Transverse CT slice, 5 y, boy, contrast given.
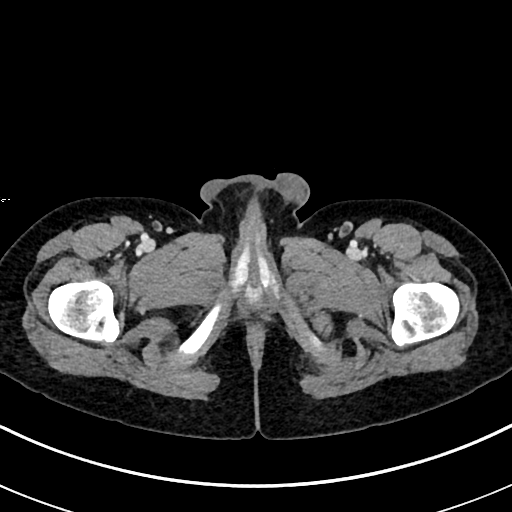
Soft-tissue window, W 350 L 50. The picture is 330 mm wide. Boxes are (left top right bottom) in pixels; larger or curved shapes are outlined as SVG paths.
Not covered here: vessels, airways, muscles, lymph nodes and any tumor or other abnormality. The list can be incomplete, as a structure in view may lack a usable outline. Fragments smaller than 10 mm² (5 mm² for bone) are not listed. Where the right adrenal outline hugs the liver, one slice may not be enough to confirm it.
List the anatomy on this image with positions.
Gonad: (278 174 305 191). Upper right femur at outline M92 281L101 282L112 291V311L118 327L117 336L112 341L71 335L59 328L50 315L48 301L56 288L67 284Z. Upper left femur at outline M432 282L449 288L456 295L458 310L453 324L445 332L430 338L404 344L396 343L392 337L395 320L394 292L405 284Z. Remaining bones at outline M217 306L218 311L215 320L207 337L201 345L192 353H186L183 350H180L182 344L194 333L210 312Z. Body surface (skin) at outline M284 173L295 174L306 183L308 197L305 208L309 212L346 200L399 198L433 206L471 231L510 276V373L460 399L402 421L344 435L297 441H274L260 436L210 441L147 433L82 413L1 376L0 257L40 218L69 202L96 196L155 198L198 211L202 207V190L211 180Z.